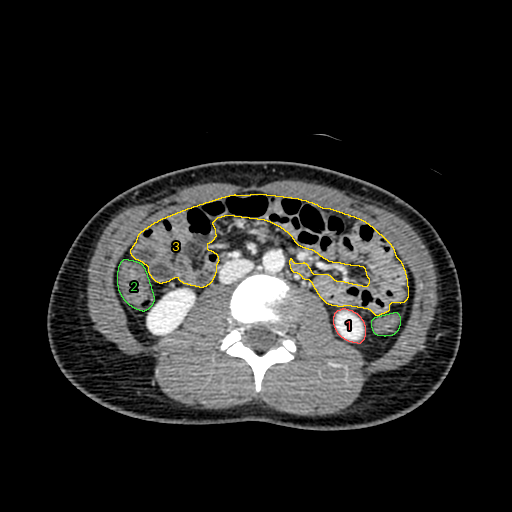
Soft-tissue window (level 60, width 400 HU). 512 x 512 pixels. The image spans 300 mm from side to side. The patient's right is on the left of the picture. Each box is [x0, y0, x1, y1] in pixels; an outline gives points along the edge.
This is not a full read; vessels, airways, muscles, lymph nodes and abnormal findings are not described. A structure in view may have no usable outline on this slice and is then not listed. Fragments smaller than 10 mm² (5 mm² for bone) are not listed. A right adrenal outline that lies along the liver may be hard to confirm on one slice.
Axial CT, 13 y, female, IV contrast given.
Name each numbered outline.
1: left kidney
2: large bowel
3: small bowel
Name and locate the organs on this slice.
Large bowel: [117, 259, 154, 311]; [371, 312, 400, 336]. Small bowel at outline 234,194 298,198 365,221 391,244 401,261 407,278 407,299 400,303 392,302 389,310 379,315 367,308 326,303 308,279 291,270 290,258 295,263 306,263 314,274 328,274 337,281 363,286 369,282 365,269 328,261 313,250 298,245 282,228 263,219 225,215 212,223 216,236 207,248 216,253 219,260 212,281 203,287 183,283 177,277 159,283 151,277 148,267 131,255 130,249 138,234 154,222. Right kidney: [146, 287, 196, 336]. Left kidney: [333, 308, 365, 343]. Bone at outline 239,328 243,328 242,333 240,334 240,341 260,357 271,349 276,349 281,346 283,344 282,342 287,339 291,340 295,346 295,351 290,353 293,356 292,359 287,362 272,364 265,371 259,391 256,391 255,389 254,373 251,366 243,358 231,356 220,347 222,340 232,330; outline 258,276 274,276 282,280 291,289 293,293 294,320 287,329 280,329 269,320 249,324 243,323 235,319 231,314 230,301 235,289 250,278. The body surface (skin) is at outline 226,160 283,160 330,168 392,192 430,222 455,265 463,315 455,360 443,382 425,402 396,419 363,428 294,428 260,420 182,425 145,421 108,409 79,391 63,375 48,342 48,301 60,265 82,227 109,200 140,182 188,166.